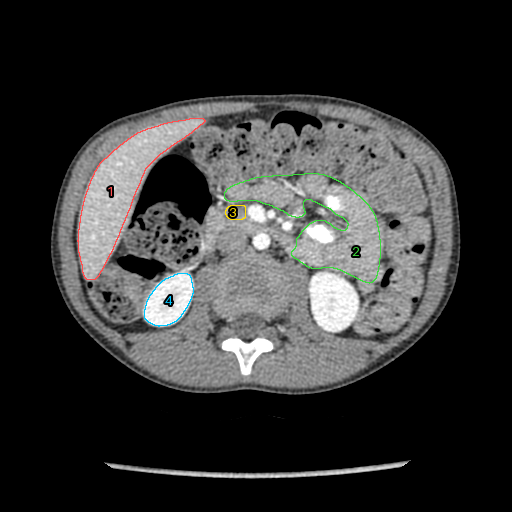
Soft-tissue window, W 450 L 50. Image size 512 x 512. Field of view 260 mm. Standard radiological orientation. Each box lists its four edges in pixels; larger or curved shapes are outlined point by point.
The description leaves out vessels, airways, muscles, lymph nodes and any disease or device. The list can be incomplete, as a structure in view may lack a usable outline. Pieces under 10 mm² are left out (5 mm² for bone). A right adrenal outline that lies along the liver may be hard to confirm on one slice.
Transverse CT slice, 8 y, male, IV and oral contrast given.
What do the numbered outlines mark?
1: liver
2: small intestine
3: pancreas
4: right kidney
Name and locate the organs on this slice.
Liver: outline (189, 118) (203, 118) (205, 121) (145, 169) (102, 270) (95, 279) (86, 279) (78, 252) (78, 229) (84, 197) (97, 166) (137, 132)
Large intestine: outline (286, 109) (300, 109) (328, 120) (342, 120) (380, 132) (399, 144) (416, 165) (430, 200) (433, 239) (422, 289) (402, 324) (390, 334) (374, 337) (354, 330) (365, 297) (373, 293) (379, 283) (384, 243) (382, 223) (372, 200) (361, 187) (339, 173) (318, 168) (254, 175) (231, 182) (201, 218) (198, 251) (193, 261) (153, 282) (143, 296) (138, 313) (130, 321) (113, 321) (98, 310) (85, 284) (97, 282) (107, 269) (153, 163) (167, 152) (184, 154) (192, 135) (206, 126) (230, 126) (246, 118) (264, 118)
Right kidney: left=144, top=273, right=193, bottom=326
Duodenum: outline (213, 206) (219, 206) (222, 209) (221, 212) (223, 217) (229, 222) (238, 223) (247, 220) (261, 226) (279, 230) (291, 236) (293, 238) (293, 243) (289, 249) (282, 249) (276, 240) (267, 232) (263, 231) (249, 234) (240, 227) (229, 225) (219, 232) (216, 237) (215, 248) (210, 252) (207, 250) (204, 240) (203, 228) (206, 214)
Small intestine: outline (304, 173) (324, 174) (340, 181) (373, 211) (379, 231) (380, 258) (377, 275) (372, 282) (362, 281) (332, 267) (308, 267) (291, 255) (296, 238) (309, 223) (325, 220) (341, 230) (347, 227) (347, 222) (329, 208) (306, 199) (303, 202) (305, 213) (295, 217) (256, 200) (229, 201) (224, 198) (227, 188) (251, 178)
Pancreas: left=225, top=205, right=245, bottom=219
Left kidney: left=311, top=272, right=358, bottom=330
Bones: outline (229, 338) (237, 338) (247, 344) (251, 343) (256, 338) (263, 338) (272, 344) (272, 348) (269, 351) (262, 352) (252, 363) (250, 372) (247, 375) (245, 375) (241, 372) (237, 356) (232, 351) (228, 351) (222, 348) (222, 343)
Skin surface: outline (243, 94) (323, 95) (370, 106) (402, 120) (424, 135) (442, 155) (451, 173) (459, 214) (459, 262) (449, 298) (434, 323) (412, 346) (378, 370) (347, 385) (302, 394) (254, 390) (203, 393) (161, 385) (133, 371) (100, 346) (74, 318) (58, 287) (51, 257) (54, 210) (66, 171) (84, 143) (105, 125) (129, 114) (180, 100)